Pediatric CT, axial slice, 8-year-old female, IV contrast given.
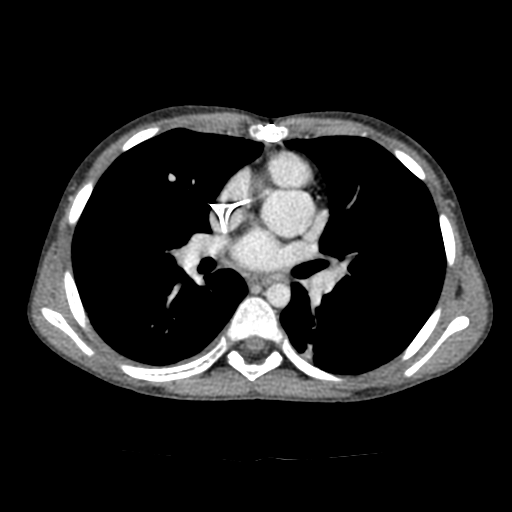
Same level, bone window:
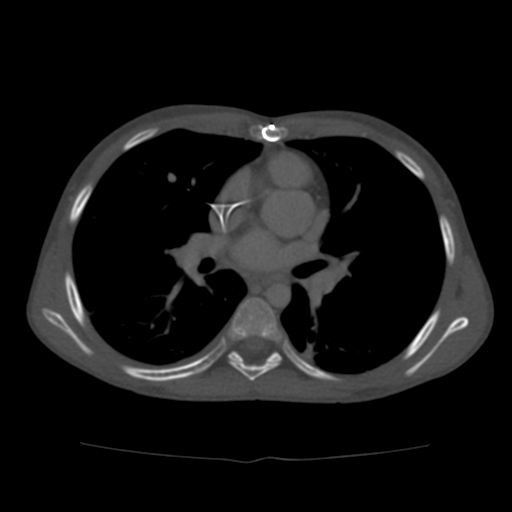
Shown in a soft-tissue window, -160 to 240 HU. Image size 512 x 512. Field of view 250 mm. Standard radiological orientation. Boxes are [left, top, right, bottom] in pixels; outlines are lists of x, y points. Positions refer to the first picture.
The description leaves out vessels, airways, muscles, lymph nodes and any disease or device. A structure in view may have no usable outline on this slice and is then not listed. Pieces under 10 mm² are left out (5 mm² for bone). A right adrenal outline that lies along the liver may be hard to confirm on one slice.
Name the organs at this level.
Right lung, heart, spinal canal, esophagus and left lung.
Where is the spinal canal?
At [242, 336, 266, 352].
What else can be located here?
- Right lung: outline 176,128 242,138 258,142 262,147 254,159 225,180 213,201 207,204 208,231 195,231 183,244 164,250 196,285 212,291 206,283 205,274 198,269 205,258 210,258 214,264 211,274 218,270 232,270 241,277 247,292 206,345 192,355 157,365 121,353 96,330 76,283 72,241 96,185 114,161 131,148 with a hole 178,280 182,281 182,288 168,311 164,308 165,296
- Heart: outline 276,149 300,152 315,163 327,193 327,219 309,251 288,269 281,272 236,269 220,258 213,245 210,211 218,195 240,168 255,156
- Esophagus: [248, 272, 275, 286]
- Left lung: outline 327,136 371,140 419,179 435,207 445,254 441,289 423,324 395,356 361,373 334,373 321,368 314,360 314,344 306,342 305,348 298,350 280,320 282,311 292,299 292,286 298,284 309,299 309,312 313,317 311,328 315,330 318,327 316,310 323,297 345,276 351,275 348,267 358,255 357,251 351,251 336,257 321,251 320,239 330,219 328,185 317,164 303,151 287,144 290,140 with a hole 358,184 358,198 345,211 343,209; [293, 260, 326, 277]
- Bones: outline 43,308 47,308 59,313 76,335 91,350 92,353 89,355 84,352 68,334 48,321 42,313; outline 66,274 69,274 71,277 79,297 83,310 83,325 80,324 73,316 70,309 64,285 64,278; [69, 184, 91, 221]; [123, 128, 157, 149]; outline 222,338 224,338 225,340 225,350 221,357 216,359 204,370 185,378 167,381 151,381 133,377 124,369 125,366 148,369 161,369 180,366 204,356 214,349 221,342; outline 232,351 236,352 242,358 243,362 246,365 262,365 266,359 274,352 277,352 280,355 281,360 275,367 259,375 253,380 250,380 230,364 228,355; [229, 298, 281, 341]; [249, 123, 287, 142]; outline 285,340 297,356 313,367 330,375 334,379 314,377 300,369 285,353 283,348; [396, 151, 424, 177]; outline 436,311 439,312 439,316 431,333 417,351 408,358 406,358 405,355 408,347 429,318; outline 459,316 465,316 468,319 468,324 464,328 450,334 437,347 425,362 412,374 407,375 405,373 406,370 419,361 435,345 449,324; outline 442,216 444,216 448,221 454,239 455,253 454,259 451,263 448,260 446,254 442,230 440,226 440,218
- Skin surface: outline 181,105 231,107 266,116 317,111 353,112 385,122 417,142 435,160 454,191 489,288 492,319 478,348 461,364 433,379 389,395 343,402 157,397 100,379 50,349 32,328 28,300 46,235 68,182 88,154 117,129 147,113